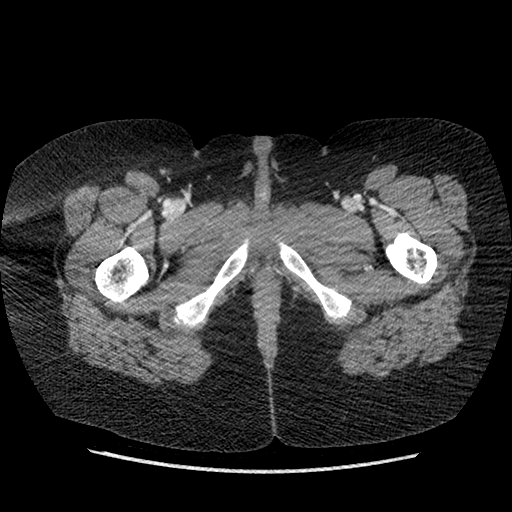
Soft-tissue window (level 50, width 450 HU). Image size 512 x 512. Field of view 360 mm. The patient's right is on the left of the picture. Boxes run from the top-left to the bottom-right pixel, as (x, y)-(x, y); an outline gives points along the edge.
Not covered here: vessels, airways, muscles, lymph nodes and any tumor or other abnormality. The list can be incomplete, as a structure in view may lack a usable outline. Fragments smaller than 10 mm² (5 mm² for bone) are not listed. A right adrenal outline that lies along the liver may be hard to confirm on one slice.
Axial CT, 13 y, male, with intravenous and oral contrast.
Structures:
Right proximal femur: (95, 247)-(148, 302)
Left proximal femur: (386, 234)-(436, 283)
Other bones: outline (246, 240) (246, 258) (242, 267) (216, 294) (203, 320) (192, 326) (186, 323) (185, 324) (180, 319) (178, 320) (179, 323) (175, 321) (174, 319) (177, 317) (176, 307) (203, 293) (214, 282) (216, 276) (228, 258); outline (281, 242) (290, 247) (299, 255) (314, 278) (319, 283) (323, 286) (333, 289) (351, 302) (350, 307) (344, 316) (334, 318) (328, 315) (316, 293) (302, 278) (286, 266) (280, 255)
Skin surface: outline (133, 118) (171, 122) (199, 144) (225, 134) (300, 134) (325, 140) (348, 124) (379, 118) (435, 118) (476, 133) (491, 157) (510, 217) (510, 294) (487, 363) (453, 417) (428, 433) (375, 445) (311, 449) (272, 443) (244, 453) (192, 453) (130, 441) (57, 414) (41, 394) (24, 363) (2, 298) (1, 215) (16, 169) (30, 154) (55, 138) (84, 126)